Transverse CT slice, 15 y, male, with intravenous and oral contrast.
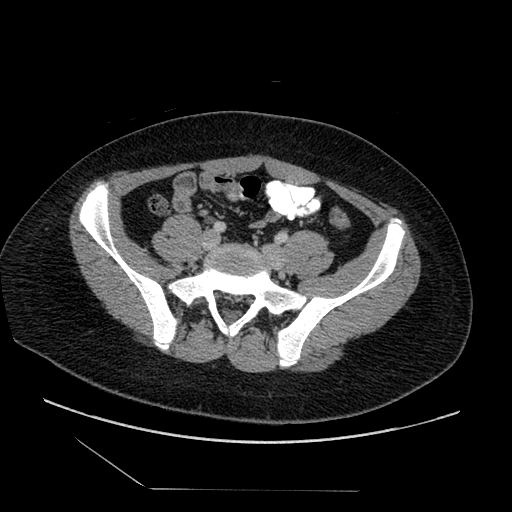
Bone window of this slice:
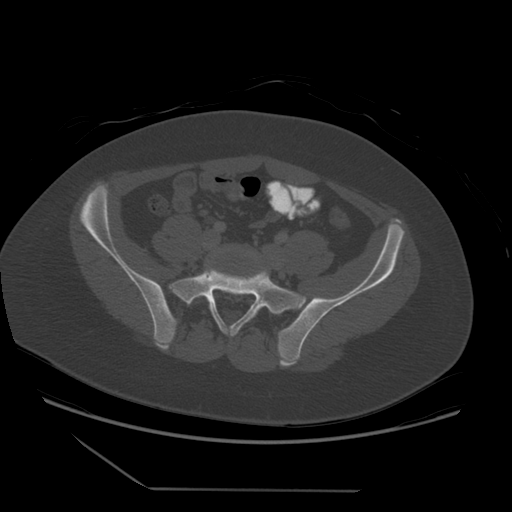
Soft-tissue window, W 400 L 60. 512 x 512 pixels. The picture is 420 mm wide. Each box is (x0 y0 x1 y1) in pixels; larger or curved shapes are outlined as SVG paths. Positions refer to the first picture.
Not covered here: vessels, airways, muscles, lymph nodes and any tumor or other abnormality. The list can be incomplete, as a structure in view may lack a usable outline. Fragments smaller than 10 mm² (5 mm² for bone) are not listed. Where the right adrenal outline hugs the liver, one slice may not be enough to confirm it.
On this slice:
Small bowel: outline M199 171L232 179L253 173L259 175L265 182L276 180L311 186L321 199V206L309 215L298 216L293 220L281 217L264 228L252 229L249 226L270 209L265 191L252 200H230L217 192L198 190L191 198L192 209L178 212L172 202L173 179L180 173Z. Large bowel at (146 193 170 216); (327 202 350 227). Bone at outline M99 185H103L107 190L109 234L117 253L131 269L160 286L168 309L176 321L173 337L166 349L156 344L152 317L138 287L80 221V211L88 194Z; outline M211 268L222 273L243 277L265 271L273 283L304 296L305 302L299 308L285 309L280 313H273L263 306L234 335H230L229 332L224 333L214 319L209 302L204 296L195 297L188 304L169 287L174 282L199 275Z with a hole M214 289L234 294L250 293L256 298L247 312L228 329L215 308L212 293Z; outline M394 219L401 222L399 225L404 233L391 273L377 285L333 307L309 332L295 362L287 366L281 365L282 358L278 351L279 332L295 320L312 298H336L360 284L376 262L386 238L388 226Z. Body surface (skin): outline M223 110L305 118L347 130L394 158L435 197L449 219L463 253L471 286L472 316L460 355L434 381L396 403L359 417L302 425H259L178 413L119 397L62 371L16 340L1 290L0 249L26 211L63 173L97 148L163 120Z.